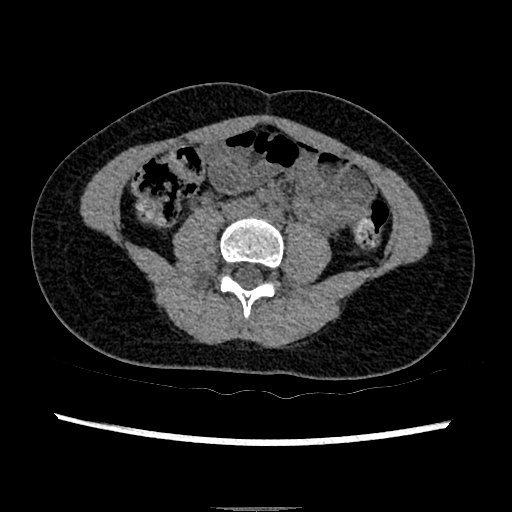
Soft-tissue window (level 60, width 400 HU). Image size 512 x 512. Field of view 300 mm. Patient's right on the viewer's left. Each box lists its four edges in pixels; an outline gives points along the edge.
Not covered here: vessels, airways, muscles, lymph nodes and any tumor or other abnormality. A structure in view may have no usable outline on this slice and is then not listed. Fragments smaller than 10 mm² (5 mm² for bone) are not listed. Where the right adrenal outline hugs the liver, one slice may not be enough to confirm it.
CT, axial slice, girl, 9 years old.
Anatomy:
| Organ or tissue | Where |
|---|---|
| Large bowel | outline (180, 145) (191, 145) (196, 148) (205, 163) (205, 177) (194, 195) (179, 201) (182, 215) (176, 223) (166, 227) (146, 225) (138, 219) (136, 213) (136, 200) (131, 189) (132, 176) (148, 158) (161, 156); left=351, top=198, right=390, bottom=250 |
| Small bowel | outline (262, 125) (272, 125) (308, 144) (353, 160) (374, 181) (376, 190) (373, 198) (365, 206) (352, 208) (343, 227) (334, 232) (324, 232) (308, 225) (279, 202) (260, 199) (253, 190) (233, 195) (216, 190) (210, 182) (200, 144) |
| Bone | left=220, top=219, right=283, bottom=267; outline (226, 276) (238, 284) (244, 290) (250, 291) (258, 286) (270, 284) (273, 287) (274, 293) (271, 296) (261, 295) (256, 298) (252, 302) (250, 312) (246, 317) (243, 312) (242, 303) (236, 294) (232, 291) (222, 291) (220, 288) (222, 279) |
| Body surface (skin) | outline (211, 82) (242, 84) (270, 92) (312, 90) (348, 100) (393, 128) (449, 188) (471, 234) (473, 278) (467, 301) (456, 322) (417, 362) (381, 377) (350, 381) (149, 368) (125, 363) (95, 350) (74, 335) (53, 312) (38, 283) (30, 246) (34, 210) (51, 174) (74, 149) (128, 112) (173, 90) |